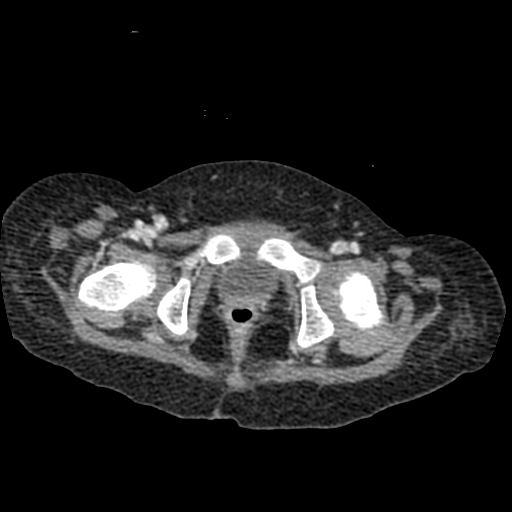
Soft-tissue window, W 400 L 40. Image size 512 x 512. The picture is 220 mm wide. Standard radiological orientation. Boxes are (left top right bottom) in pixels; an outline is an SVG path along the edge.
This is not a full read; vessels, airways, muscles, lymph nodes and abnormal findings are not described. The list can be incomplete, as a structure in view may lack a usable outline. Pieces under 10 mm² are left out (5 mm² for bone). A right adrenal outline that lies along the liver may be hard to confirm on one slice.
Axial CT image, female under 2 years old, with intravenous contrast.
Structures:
Right proximal femur at outline M126 262H141L154 269L156 280L150 292L139 294L118 310L101 309L79 299L78 290L87 276L114 264Z. Urinary bladder at (217 259 278 304). Rectum at (224 305 257 352). Left proximal femur: (339 272 379 327). Other bones at (157 278 189 334); (200 235 239 263); outline M271 239L283 240L287 242L299 255L308 259L316 260L319 263V270L311 279L303 282L293 270L279 268L270 261L261 258L258 253L259 250L267 240Z; outline M308 286H313L315 299L320 309L331 322L333 331L330 335L321 340L303 347L298 343L297 339L302 323V289Z. Outer skin contour: outline M228 160L270 161L302 170L351 194L404 232L444 234L476 249L493 271L504 299L503 318L488 358L475 370L431 393L345 425L319 429H255L224 420L179 417L149 407L34 355L18 340L1 304V214L25 188L42 178L63 172L100 174L142 187L193 166Z.